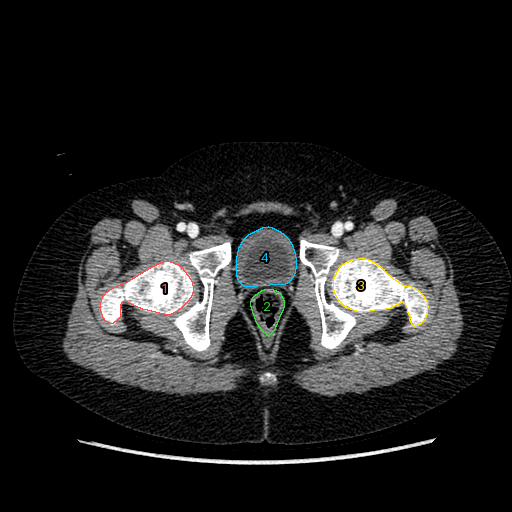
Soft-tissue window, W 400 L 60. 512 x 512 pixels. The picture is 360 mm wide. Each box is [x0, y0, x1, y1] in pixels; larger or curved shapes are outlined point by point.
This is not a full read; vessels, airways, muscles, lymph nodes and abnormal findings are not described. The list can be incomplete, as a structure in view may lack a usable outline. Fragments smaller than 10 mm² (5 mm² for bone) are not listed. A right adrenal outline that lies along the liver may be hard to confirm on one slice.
CT, axial slice, boy aged 13, IV and oral contrast given.
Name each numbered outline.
1: right proximal femur
2: rectum
3: left proximal femur
4: urinary bladder
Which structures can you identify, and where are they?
- Urinary bladder: outline 268,226 283,233 291,242 296,257 295,273 291,280 285,284 243,286 236,276 238,247 248,234
- Rectum: outline 264,289 273,289 278,291 284,300 284,307 275,329 268,336 260,329 256,323 250,306 250,301 252,297
- Right proximal femur: outline 163,261 178,264 189,276 193,285 193,292 189,300 171,314 142,309 123,301 120,305 120,317 113,323 105,321 100,311 100,301 105,292
- Left proximal femur: outline 358,258 371,260 403,285 417,289 427,301 425,319 413,326 409,320 407,308 402,302 390,308 369,311 356,311 344,306 334,293 333,278 342,264
- Other bones: outline 226,242 230,248 229,262 212,277 213,293 209,313 209,344 205,349 199,351 186,341 175,323 179,316 203,300 204,285 202,278 209,275 206,271 201,273 192,264 190,255; [258, 372, 275, 385]; outline 302,240 312,244 328,246 338,252 337,257 328,271 322,274 325,278 323,295 328,304 332,304 351,315 355,323 345,337 332,348 325,347 322,344 322,320 315,293 317,277 312,269 303,263 300,258 300,243
- Skin surface: outline 228,142 305,142 323,146 376,174 438,190 473,214 494,239 510,267 509,298 495,344 479,377 445,403 400,425 343,441 292,447 267,442 199,445 145,435 87,410 32,372 24,362 14,337 14,305 28,261 55,220 91,192 119,182 155,176 196,150